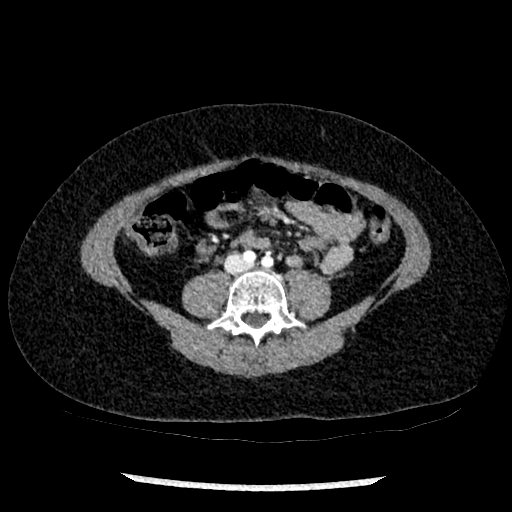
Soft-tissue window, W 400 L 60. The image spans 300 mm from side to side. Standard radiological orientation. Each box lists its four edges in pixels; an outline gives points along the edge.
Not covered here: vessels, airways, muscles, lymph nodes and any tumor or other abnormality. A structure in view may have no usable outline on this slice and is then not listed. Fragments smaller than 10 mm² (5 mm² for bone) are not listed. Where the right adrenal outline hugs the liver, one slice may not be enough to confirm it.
Pediatric CT, axial slice, female aged 8, IV contrast given.
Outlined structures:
Large intestine: outline (172, 189) (185, 193) (188, 199) (186, 217) (178, 228) (178, 247) (167, 256) (146, 255) (126, 237) (125, 227) (148, 201) (162, 192); left=368, top=204, right=392, bottom=245. The small intestine is at outline (248, 157) (267, 160) (315, 180) (336, 182) (348, 188) (363, 209) (365, 227) (358, 237) (349, 242) (353, 256) (345, 267) (328, 274) (308, 267) (287, 265) (284, 262) (286, 256) (299, 250) (297, 241) (311, 230) (289, 211) (268, 200) (254, 198) (246, 201) (245, 220) (237, 227) (218, 229) (202, 220) (190, 200) (189, 182) (198, 176) (233, 167); outline (248, 227) (253, 228) (253, 235) (256, 238) (270, 238) (273, 242) (272, 245) (265, 249) (257, 250) (241, 244) (237, 240) (237, 236) (240, 232). The bones are at outline (253, 272) (273, 273) (279, 276) (279, 284) (286, 299) (287, 312) (292, 313) (293, 317) (303, 324) (283, 327) (279, 333) (272, 330) (266, 331) (260, 337) (257, 345) (252, 335) (247, 332) (233, 334) (230, 329) (226, 330) (220, 325) (208, 328) (226, 311) (230, 288) (234, 282) with a hole (255, 308) (260, 311) (268, 311) (271, 314) (271, 318) (257, 329) (250, 327) (240, 319) (242, 312). Skin surface at outline (267, 102) (340, 112) (392, 134) (430, 163) (472, 208) (490, 236) (510, 279) (510, 296) (497, 337) (475, 384) (449, 401) (375, 417) (292, 418) (241, 423) (141, 421) (88, 407) (57, 391) (35, 372) (23, 356) (14, 337) (8, 311) (8, 289) (14, 263) (22, 241) (41, 208) (89, 155) (139, 124) (201, 106).